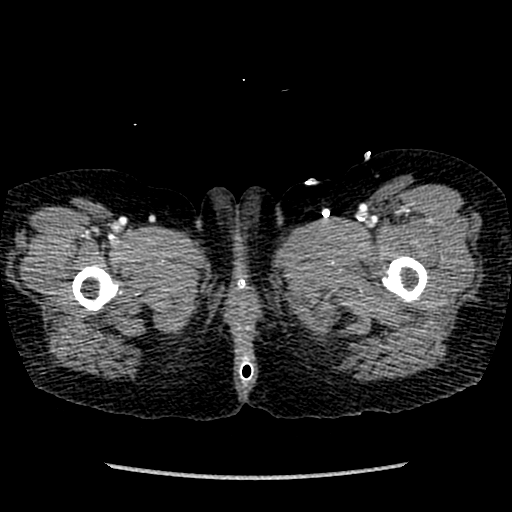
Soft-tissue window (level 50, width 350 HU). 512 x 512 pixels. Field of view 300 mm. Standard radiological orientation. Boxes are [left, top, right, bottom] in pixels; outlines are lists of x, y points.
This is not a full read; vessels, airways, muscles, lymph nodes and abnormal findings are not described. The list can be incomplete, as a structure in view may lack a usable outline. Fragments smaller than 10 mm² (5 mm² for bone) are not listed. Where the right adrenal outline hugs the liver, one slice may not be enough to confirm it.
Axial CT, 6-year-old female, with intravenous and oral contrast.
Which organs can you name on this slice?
Right proximal femur and left proximal femur.
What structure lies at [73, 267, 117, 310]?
Right proximal femur.
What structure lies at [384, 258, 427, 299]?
Left proximal femur.
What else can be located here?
- Skin surface: outline 399,148 434,150 468,162 497,185 510,213 510,298 489,359 479,378 468,388 446,399 400,413 370,412 334,419 288,419 246,408 224,418 198,421 173,417 139,419 101,412 59,399 41,389 32,379 14,339 1,298 1,213 8,196 18,185 66,170 112,169 153,186 176,191 187,197 198,211 203,196 213,189 228,190 238,199 245,190 262,188 278,202 281,192 300,182 312,187 324,180 335,180 366,156